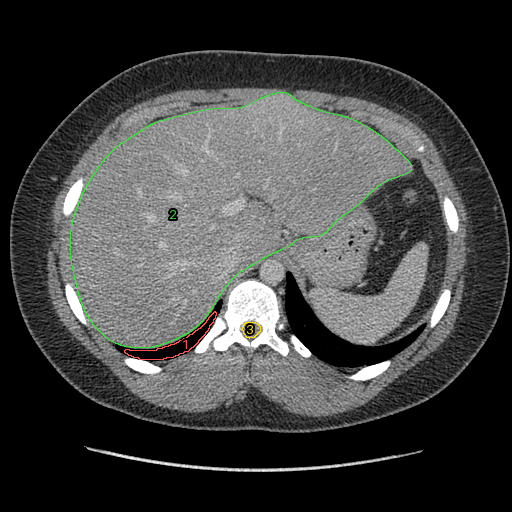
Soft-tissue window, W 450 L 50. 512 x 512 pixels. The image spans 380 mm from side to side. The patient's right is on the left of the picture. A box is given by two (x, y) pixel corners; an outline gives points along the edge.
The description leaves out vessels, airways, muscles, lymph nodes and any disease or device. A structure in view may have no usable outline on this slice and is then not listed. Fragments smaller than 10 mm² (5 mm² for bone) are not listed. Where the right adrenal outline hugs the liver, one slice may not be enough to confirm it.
Transverse CT slice, girl aged 14, with intravenous and oral contrast.
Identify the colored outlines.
1: right lung
2: liver
3: vertebral canal
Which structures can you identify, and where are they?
Liver: outline (276, 92) (286, 92) (309, 106) (346, 116) (367, 126) (398, 150) (411, 164) (411, 170) (379, 185) (322, 235) (300, 238) (238, 273) (223, 289) (208, 314) (188, 333) (152, 347) (130, 347) (109, 340) (84, 311) (70, 259) (74, 212) (98, 166) (117, 145) (154, 122) (199, 110) (241, 107). Right lung at outline (214, 311) (216, 312) (216, 315) (208, 330) (198, 342) (188, 351) (185, 351) (173, 357) (167, 357) (163, 359) (139, 359) (137, 357) (128, 355) (124, 352) (125, 349) (155, 350) (157, 348) (173, 344) (185, 338) (199, 328). Vertebral canal at outline (246, 322) (255, 322) (260, 326) (260, 331) (254, 337) (246, 337) (243, 333) (242, 327). Left lung: outline (288, 274) (293, 277) (302, 298) (319, 322) (333, 335) (354, 346) (372, 348) (385, 346) (398, 342) (412, 333) (417, 334) (402, 349) (376, 363) (354, 366) (329, 363) (313, 353) (299, 339) (290, 325) (286, 313) (286, 276). Stomach: outline (361, 205) (369, 210) (374, 223) (374, 236) (365, 255) (361, 278) (355, 284) (341, 288) (328, 288) (314, 283) (296, 261) (295, 244) (302, 239) (313, 239) (332, 230). Spleen at outline (420, 242) (426, 243) (428, 253) (419, 296) (407, 315) (375, 341) (357, 341) (343, 335) (320, 315) (311, 301) (310, 293) (318, 287) (361, 295) (380, 293) (405, 255). Large bowel at (404, 189)-(418, 201). Bone at outline (80, 179) (82, 181) (82, 188) (78, 200) (74, 208) (68, 214) (66, 214) (63, 211) (63, 203) (65, 197) (70, 188); outline (67, 285) (69, 285) (73, 289) (77, 296) (85, 318) (85, 323) (83, 323) (76, 316) (68, 303) (65, 289); outline (129, 358) (143, 360) (160, 369) (159, 371) (152, 374) (140, 372) (130, 367) (125, 362); outline (219, 317) (225, 324) (225, 327) (209, 342) (208, 347) (204, 352) (196, 352) (196, 347) (210, 331) (216, 322) (217, 318); outline (248, 280) (260, 282) (275, 294) (279, 317) (275, 323) (274, 331) (287, 345) (286, 355) (266, 343) (260, 343) (253, 347) (235, 341) (225, 350) (215, 349) (214, 340) (228, 330) (224, 314) (227, 311) (230, 292) (242, 282) with a hole (254, 318) (263, 329) (250, 343) (239, 330) (241, 324); outline (292, 337) (295, 337) (309, 351) (310, 354) (307, 357) (303, 356) (295, 349) (291, 339); outline (387, 361) (389, 362) (388, 366) (381, 373) (374, 377) (364, 380) (356, 380) (352, 378) (352, 376) (365, 367); (419, 146)-(423, 149); outline (445, 290) (448, 290) (450, 293) (448, 305) (442, 316) (433, 326) (431, 324) (431, 316) (440, 296); outline (446, 198) (449, 199) (453, 204) (458, 217) (458, 226) (455, 231) (450, 229) (447, 224) (443, 205) (444, 200). Body surface (skin): outline (198, 50) (318, 54) (374, 62) (424, 84) (463, 124) (487, 167) (503, 207) (510, 231) (510, 278) (499, 314) (485, 342) (466, 367) (441, 391) (394, 415) (333, 431) (196, 431) (143, 421) (93, 401) (73, 387) (38, 347) (22, 317) (10, 264) (12, 208) (29, 164) (57, 126) (108, 80) (147, 60).